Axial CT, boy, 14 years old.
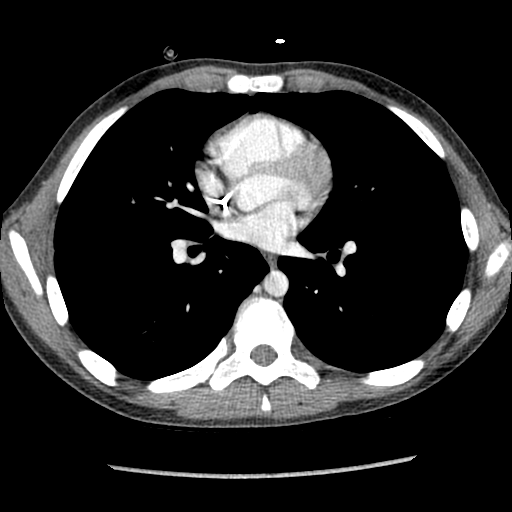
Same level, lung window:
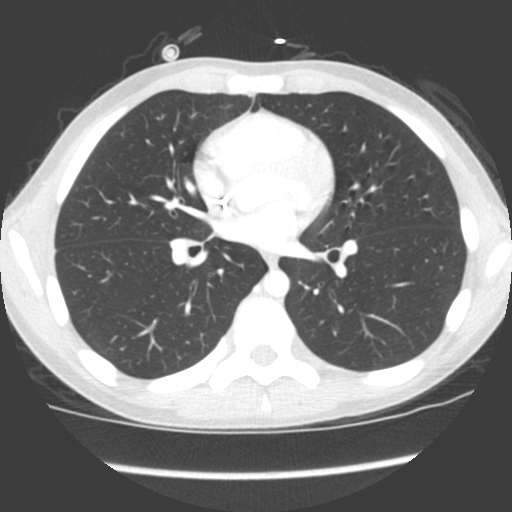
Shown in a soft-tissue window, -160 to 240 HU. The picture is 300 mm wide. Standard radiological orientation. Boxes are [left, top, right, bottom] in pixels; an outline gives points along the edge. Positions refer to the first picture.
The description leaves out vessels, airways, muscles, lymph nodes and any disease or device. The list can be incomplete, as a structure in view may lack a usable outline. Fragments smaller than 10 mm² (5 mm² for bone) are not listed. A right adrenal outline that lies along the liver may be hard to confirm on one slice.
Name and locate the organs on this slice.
- Spinal canal: outline 260,344 267,344 271,346 276,353 275,359 266,366 261,366 255,363 250,355 252,349
- Right lung: outline 173,89 201,94 242,94 246,96 248,110 214,129 193,161 195,180 187,180 185,188 190,193 197,191 200,194 207,207 205,211 185,205 177,197 170,200 159,195 152,197 163,202 168,210 178,208 205,221 212,230 210,238 217,236 254,248 268,269 240,301 229,328 203,358 174,373 140,379 117,369 92,349 74,328 56,276 54,232 60,207 101,138 139,103 158,92 with a hole 177,237 201,241 201,246 191,246 188,252 193,256 203,249 207,253 205,260 197,266 175,264 169,243
- Left lung: outline 291,92 350,92 370,100 405,124 445,167 457,197 459,227 467,259 461,287 445,314 441,332 426,349 407,361 371,371 354,371 333,365 305,345 286,311 284,298 290,289 290,279 278,266 278,260 282,256 328,260 328,249 311,251 298,238 328,203 334,191 332,159 321,140 306,127 258,108 253,100 261,93 with a hole 348,239 356,241 358,250 344,261 346,274 340,278 330,264 339,258 339,251 335,249
- Heart: outline 255,112 278,116 310,133 322,145 331,164 331,187 324,204 302,231 278,250 263,249 221,234 211,219 197,181 198,160 209,139 230,121
- Esophagus: [267, 253, 275, 268]
- Bones: outline 12,231 18,234 25,242 33,270 41,287 41,293 37,293 34,290 26,273 16,259 10,241 10,233; outline 49,278 53,278 56,281 67,311 66,319 62,324 56,320 50,307 46,287; outline 122,108 125,109 124,111 102,133 96,141 79,168 67,192 63,198 59,200 57,197 58,188 69,163 81,143 97,124; outline 84,351 93,352 107,361 113,367 114,383 112,385 109,385 98,379 82,363 79,354; outline 255,298 275,301 280,305 292,327 289,346 292,357 312,368 319,379 313,388 290,375 278,376 265,384 244,374 222,389 214,390 209,383 213,373 182,390 155,392 150,388 154,381 196,365 224,339 226,353 216,362 215,370 235,352 236,324 248,307 259,301 253,301 with a hole 260,343 270,345 278,354 265,367 257,365 249,357 250,351; outline 237,75 245,76 249,79 263,76 276,76 280,78 281,84 276,90 271,91 253,90 249,88 245,91 235,91 229,87 228,82 230,79; [262, 397, 270, 410]; outline 411,361 419,361 422,363 422,366 413,376 402,383 389,386 376,386 366,383 366,381 370,378 370,375 373,372 394,368; outline 392,107 409,114 421,122 438,141 443,150 443,155 439,155 432,149 401,117 391,109; outline 465,290 469,293 470,296 469,305 460,324 453,330 447,322 447,315 456,298; outline 465,209 468,210 473,216 477,227 478,241 473,249 467,244 462,230 461,214 462,211; [486, 254, 504, 275]; [497, 244, 507, 254]
- Skin surface: outline 182,58 348,64 395,82 421,98 445,119 477,159 510,215 510,298 494,329 468,358 417,395 376,411 300,425 229,429 174,427 124,417 75,390 42,362 14,326 1,298 1,216 65,130 89,105 127,78 161,61 173,63